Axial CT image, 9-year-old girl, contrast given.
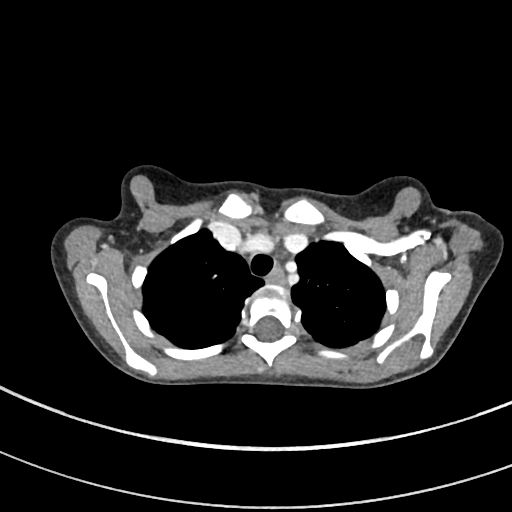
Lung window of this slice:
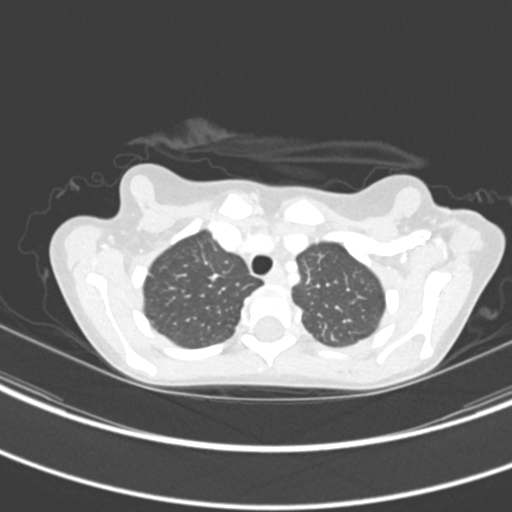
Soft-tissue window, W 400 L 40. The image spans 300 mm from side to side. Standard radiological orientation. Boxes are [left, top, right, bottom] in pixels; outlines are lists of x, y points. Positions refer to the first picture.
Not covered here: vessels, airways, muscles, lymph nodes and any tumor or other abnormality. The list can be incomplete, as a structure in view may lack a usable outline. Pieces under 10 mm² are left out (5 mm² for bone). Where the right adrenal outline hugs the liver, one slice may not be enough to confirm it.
Anatomy:
- Right lung: outline 203,229 208,230 224,250 237,254 248,265 255,256 262,254 271,259 271,267 260,277 262,285 244,299 233,334 219,343 190,349 175,344 153,328 143,311 142,287 148,269 158,255
- Spinal canal: [255, 316, 282, 341]
- Esophagus: [266, 266, 286, 285]
- Left lung: outline 320,241 341,244 377,276 385,294 385,310 377,329 370,336 344,347 331,347 317,341 304,327 302,311 292,300 292,287 300,279 296,256 310,244
- Bones: outline 90,273 100,275 105,279 107,285 107,302 109,310 116,325 130,348 140,357 154,366 156,369 156,372 154,374 151,374 142,369 135,368 126,361 126,352 124,345 108,316 101,292 96,286 88,283 86,280 88,274; [132, 266, 146, 287]; [133, 310, 152, 337]; [165, 345, 221, 359]; outline 198,219 201,221 198,229 195,232 185,235 172,242 171,240 174,236; [219, 194, 251, 218]; outline 245,334 251,335 259,342 265,343 275,342 286,335 293,336 295,338 295,341 291,345 280,351 273,358 270,365 262,356 242,341 242,337; [249, 298, 290, 327]; [266, 286, 283, 294]; [285, 200, 323, 224]; [321, 351, 343, 357]; [344, 242, 371, 265]; [373, 325, 393, 347]; outline 435,271 448,273 450,275 450,279 443,285 438,294 429,338 429,344 432,349 431,354 423,358 420,356 426,337 423,333 419,332 395,346 383,361 379,362 377,360 378,356 388,346 408,334 423,313 425,283 428,276; [386, 290, 398, 313]
- Skin surface: outline 148,165 194,182 235,180 336,194 358,192 395,176 412,178 439,205 474,213 493,225 502,239 501,255 444,355 430,369 405,381 366,389 251,383 147,383 114,366 86,336 58,283 51,247 59,229 69,221 113,215 120,203 126,175 137,167